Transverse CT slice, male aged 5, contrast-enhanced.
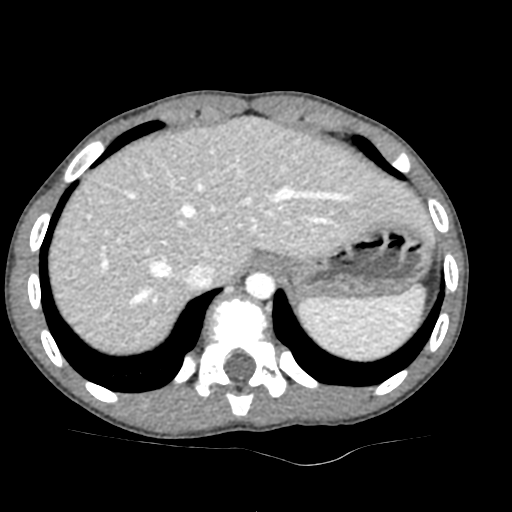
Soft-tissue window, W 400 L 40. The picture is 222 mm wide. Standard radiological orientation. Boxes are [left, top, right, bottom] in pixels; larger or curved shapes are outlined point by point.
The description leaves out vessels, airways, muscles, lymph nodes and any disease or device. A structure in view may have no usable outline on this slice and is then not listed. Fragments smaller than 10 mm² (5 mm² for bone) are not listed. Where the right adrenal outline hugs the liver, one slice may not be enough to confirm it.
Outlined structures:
[{"structure": "right lung", "location": ["outline 72,185 75,185 61,209 47,248 47,277 59,315 87,346 115,357 151,352 171,334 191,300 217,291 205,310 197,341 183,356 173,378 160,387 147,391 114,391 87,379 68,362 48,327 42,308 40,250 52,215", "outline 154,120 162,123 163,125 154,131 151,131 145,135 142,135 126,143 97,163 98,159 106,149 121,134 145,122 151,122"]},
{"structure": "liver", "location": ["outline 238,117 264,118 330,143 403,185 425,212 434,245 428,247 405,224 390,222 373,227 312,258 295,259 269,247 256,247 249,251 239,272 219,285 215,284 217,271 210,263 194,263 184,274 193,294 160,341 129,353 105,351 91,345 63,315 50,281 50,251 70,199 98,167 137,142"]},
{"structure": "spinal canal", "location": ["outline 235,354 243,354 248,356 253,360 255,366 252,375 243,381 233,380 228,375 225,369 226,362 231,356"]},
{"structure": "esophagus", "location": ["[258, 257, 274, 269]"]},
{"structure": "left lung", "location": ["outline 279,290 285,295 302,330 318,347 337,358 364,363 381,360 400,349 422,326 440,293 442,299 427,340 407,366 371,385 337,385 323,383 306,372 298,364 292,351 276,336 272,309 274,295", "outline 355,136 361,136 368,140 375,147 384,160 392,168 395,169 401,177 389,173 367,156 354,143 353,137"]},
{"structure": "stomach", "location": ["outline 387,224 402,224 432,253 428,269 403,289 378,294 300,296 280,268 281,259 306,261 319,258"]},
{"structure": "spleen", "location": ["outline 418,282 425,290 424,310 418,325 398,347 375,359 348,359 333,353 310,335 297,313 298,305 312,296 385,296 403,292"]},
{"structure": "bones", "location": ["[27, 274, 40, 308]", "[30, 214, 49, 251]", "[41, 330, 62, 366]", "outline 93,142 99,142 103,147 102,151 82,173 76,178 67,181 65,179 65,174 69,165 85,147", "[85, 382, 117, 402]", "[175, 357, 194, 382]", "outline 235,298 254,304 264,316 265,326 261,330 263,336 260,340 272,345 277,369 285,381 285,389 276,397 262,383 250,385 249,380 256,369 256,363 241,347 231,349 224,359 223,370 228,383 212,382 207,387 209,393 206,396 199,394 196,389 200,379 202,356 209,345 217,342 213,337 213,328 217,324 214,317 216,308 222,302 229,302", "[227, 394, 252, 415]", "outline 286,351 288,351 291,354 296,364 316,382 317,384 314,387 307,387 298,383 280,367 280,357 282,353", "[376, 371, 407, 394]", "[393, 153, 409, 171]", "[428, 200, 448, 232]", "[430, 314, 448, 351]", "[444, 254, 458, 290]"]},
{"structure": "skin surface", "location": ["outline 202,90 294,91 336,102 399,136 425,163 447,194 458,218 467,254 467,291 461,326 450,352 436,371 391,409 369,419 343,425 293,426 197,439 147,437 112,425 76,403 43,374 18,341 1,300 1,269 14,230 30,200 70,152 103,124 163,98"]}]